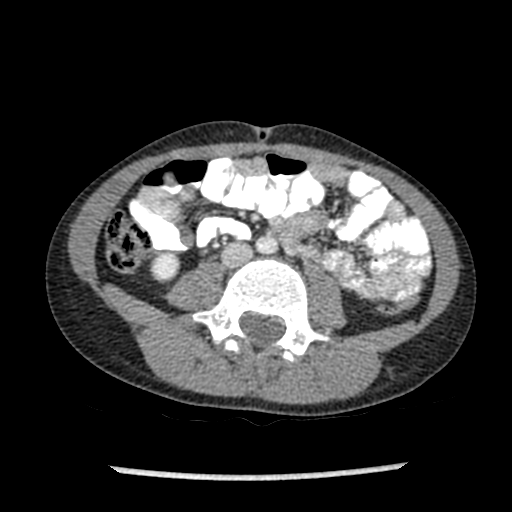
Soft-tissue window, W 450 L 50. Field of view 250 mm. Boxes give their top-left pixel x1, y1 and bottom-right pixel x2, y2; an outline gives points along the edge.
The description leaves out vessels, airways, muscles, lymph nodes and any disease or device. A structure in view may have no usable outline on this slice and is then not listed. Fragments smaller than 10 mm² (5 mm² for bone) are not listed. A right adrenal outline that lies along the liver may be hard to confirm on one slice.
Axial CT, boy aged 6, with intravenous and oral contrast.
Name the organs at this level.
Small intestine, large intestine and right kidney.
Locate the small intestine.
Outline [265, 152, 358, 170, 384, 186, 416, 216, 427, 235, 432, 265, 422, 287, 404, 299, 376, 299, 344, 286, 315, 256, 272, 235, 253, 239, 220, 235, 198, 249, 155, 248, 148, 230, 128, 212, 128, 200, 139, 179, 168, 160, 227, 158].
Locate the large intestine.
At x1=104 y1=208 x2=152 y2=272; outline [415, 296, 418, 297, 417, 303, 409, 310, 398, 315, 388, 315, 377, 311, 376, 307, 379, 304, 385, 303, 390, 305, 396, 305, 405, 302].
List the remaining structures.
- Right kidney: x1=151 y1=252 x2=178 y2=278
- Skeleton: outline [252, 262, 282, 263, 299, 275, 306, 291, 309, 326, 328, 339, 312, 340, 302, 354, 293, 353, 293, 359, 289, 360, 283, 353, 290, 350, 277, 342, 286, 330, 284, 320, 278, 315, 246, 310, 238, 318, 243, 335, 230, 334, 220, 340, 214, 339, 204, 322, 194, 320, 194, 314, 213, 309, 233, 275]; x1=225 y1=339 x2=238 y2=350
- Outer skin contour: outline [221, 120, 257, 126, 303, 124, 332, 132, 398, 166, 439, 199, 458, 224, 469, 247, 475, 271, 475, 305, 471, 324, 459, 349, 443, 368, 415, 389, 389, 401, 333, 417, 297, 419, 199, 407, 167, 399, 106, 373, 71, 345, 54, 319, 46, 291, 47, 253, 61, 217, 85, 187, 130, 154, 182, 128]